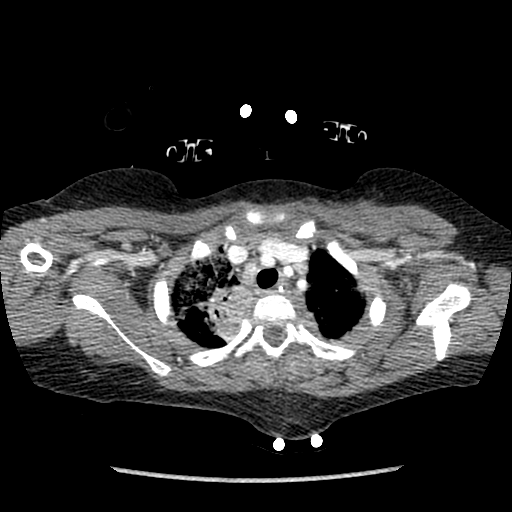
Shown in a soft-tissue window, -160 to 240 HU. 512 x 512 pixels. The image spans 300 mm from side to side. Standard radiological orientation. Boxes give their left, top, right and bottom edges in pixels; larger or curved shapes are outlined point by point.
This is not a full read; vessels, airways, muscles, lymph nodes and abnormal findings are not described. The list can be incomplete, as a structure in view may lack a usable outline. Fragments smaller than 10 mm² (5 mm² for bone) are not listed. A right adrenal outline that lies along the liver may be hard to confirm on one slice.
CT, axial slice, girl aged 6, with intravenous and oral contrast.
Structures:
Vertebral canal: outline (269, 322) (279, 322) (285, 327) (286, 330) (285, 338) (276, 345) (269, 343) (264, 339) (264, 327). Right lung: outline (192, 307) (199, 309) (205, 314) (204, 319) (209, 329) (215, 335) (221, 338) (224, 342) (221, 346) (206, 347) (200, 345) (190, 339) (181, 330) (178, 323) (184, 317) (187, 310). Left lung: outline (318, 249) (324, 250) (350, 273) (365, 303) (358, 321) (351, 329) (336, 338) (329, 338) (321, 333) (314, 315) (306, 304) (308, 264) (310, 256). The esophagus is at left=274, top=281, right=291, bottom=296. The bone is at outline (30, 243) (38, 244) (44, 250) (51, 254) (51, 264) (43, 272) (29, 271) (21, 261) (20, 253) (22, 249); outline (76, 295) (84, 295) (93, 298) (102, 307) (115, 326) (113, 326) (106, 319) (99, 316) (96, 313) (84, 308) (77, 307) (73, 301) (73, 298); outline (118, 331) (139, 350) (166, 365) (169, 368) (167, 373) (162, 375) (154, 371) (147, 360) (126, 341); outline (159, 282) (164, 282) (168, 290) (168, 312) (164, 321) (162, 321) (158, 317) (154, 307) (154, 292) (156, 285); left=192, top=241, right=209, bottom=257; outline (243, 320) (247, 320) (249, 322) (251, 325) (251, 329) (232, 349) (225, 353) (218, 361) (210, 365) (202, 366) (194, 362) (192, 359) (192, 356) (194, 354) (226, 346) (238, 334) (241, 328) (241, 322); left=226, top=227, right=235, bottom=239; outline (288, 324) (292, 324) (297, 331) (299, 330) (298, 327) (301, 325) (319, 340) (350, 350) (351, 354) (343, 359) (328, 359) (320, 357) (314, 353) (312, 347) (307, 342) (299, 342) (295, 338) (277, 356) (269, 355) (258, 342) (253, 344) (250, 349) (247, 349) (241, 354) (236, 354) (238, 349) (244, 345) (253, 335) (257, 326) (262, 327) (262, 337) (270, 346) (274, 348) (279, 347) (287, 337); left=248, top=212, right=261, bottom=222; outline (272, 293) (275, 293) (289, 301) (293, 309) (293, 317) (276, 317) (274, 319) (266, 320) (254, 314) (257, 302) (260, 299); left=296, top=222, right=314, bottom=238; outline (331, 242) (335, 242) (341, 251) (355, 263) (357, 267) (356, 273) (350, 271) (330, 253) (328, 249) (328, 244); outline (376, 298) (379, 298) (385, 306) (383, 318) (377, 325) (375, 325) (372, 322) (370, 316) (370, 307) (374, 299); outline (450, 284) (456, 284) (466, 288) (470, 299) (465, 307) (455, 311) (448, 318) (447, 321) (451, 335) (444, 356) (438, 359) (435, 352) (433, 338) (435, 327) (429, 324) (418, 324) (416, 320) (426, 306) (442, 294). Body surface (skin): outline (126, 167) (158, 172) (189, 196) (204, 196) (260, 179) (288, 179) (340, 188) (370, 170) (387, 167) (409, 170) (436, 181) (510, 230) (510, 299) (485, 368) (469, 385) (420, 393) (339, 418) (310, 439) (297, 440) (273, 437) (225, 413) (132, 401) (91, 401) (42, 387) (32, 378) (22, 359) (1, 299) (1, 217) (15, 206) (54, 194) (85, 176).